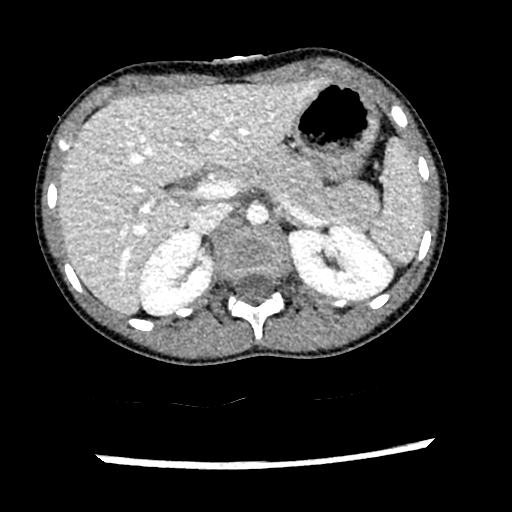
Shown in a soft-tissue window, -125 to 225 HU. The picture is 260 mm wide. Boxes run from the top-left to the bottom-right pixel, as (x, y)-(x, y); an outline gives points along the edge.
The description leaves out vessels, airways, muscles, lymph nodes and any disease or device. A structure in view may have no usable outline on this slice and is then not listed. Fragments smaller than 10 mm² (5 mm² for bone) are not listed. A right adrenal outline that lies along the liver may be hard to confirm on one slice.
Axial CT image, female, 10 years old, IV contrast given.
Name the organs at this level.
Liver, right kidney, pancreas, vertebral canal, left kidney, stomach and spleen.
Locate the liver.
Outline (321, 78) (329, 79) (303, 104) (288, 130) (254, 163) (234, 170) (203, 171) (165, 184) (162, 194) (187, 207) (187, 218) (183, 227) (161, 239) (145, 258) (137, 281) (139, 307) (135, 313) (116, 311) (89, 290) (77, 274) (66, 249) (59, 195) (66, 156) (90, 117) (106, 106) (133, 95) (234, 84) (299, 85).
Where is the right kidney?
Outline (183, 231) (199, 234) (201, 239) (195, 262) (198, 264) (206, 256) (210, 257) (210, 282) (203, 293) (187, 305) (168, 315) (153, 315) (144, 308) (139, 295) (142, 270) (150, 254) (162, 241).
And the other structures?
Pancreas: (180, 197)-(206, 209); outline (279, 143) (303, 158) (328, 187) (349, 180) (373, 185) (379, 195) (380, 210) (372, 217) (368, 229) (362, 232) (347, 225) (331, 223) (289, 198) (274, 204) (261, 187) (240, 189) (234, 182) (220, 179) (214, 174) (220, 170) (234, 172) (248, 168)
Vertebral canal: (243, 277)-(267, 299)
Left kidney: outline (331, 226) (341, 226) (364, 234) (390, 262) (394, 274) (382, 290) (365, 299) (346, 299) (322, 293) (302, 279) (292, 260) (289, 234) (295, 230) (327, 234)
Stomach: outline (334, 81) (361, 91) (379, 116) (378, 136) (365, 167) (358, 175) (341, 182) (329, 181) (319, 174) (298, 151) (294, 139) (294, 126) (302, 108) (324, 85)
Spleen: outline (393, 136) (403, 143) (413, 162) (420, 186) (423, 214) (423, 226) (416, 250) (411, 259) (402, 266) (393, 263) (370, 234) (373, 220) (383, 210) (384, 153) (388, 141)
Bone: (47, 184)-(57, 208); (59, 140)-(68, 150); (65, 264)-(81, 291); (129, 319)-(153, 331); (176, 307)-(191, 316); outline (275, 293) (278, 293) (280, 295) (283, 305) (278, 311) (268, 315) (264, 319) (261, 325) (261, 337) (258, 339) (256, 338) (254, 329) (248, 320) (241, 316) (235, 316) (232, 314) (232, 311) (229, 307) (229, 299) (233, 297) (236, 301) (241, 301) (250, 306) (257, 307) (266, 300) (270, 299); (335, 299)-(345, 306); (370, 294)-(388, 308); (391, 106)-(407, 126); (418, 157)-(428, 179); (418, 231)-(430, 259)
Body surface (skin): outline (303, 47) (338, 50) (379, 72) (408, 100) (437, 148) (447, 181) (447, 225) (439, 261) (419, 300) (384, 333) (359, 347) (327, 357) (263, 356) (210, 365) (182, 365) (141, 355) (94, 330) (74, 311) (56, 284) (42, 253) (35, 224) (38, 167) (46, 141) (63, 112) (92, 83) (131, 64) (159, 60) (211, 60)